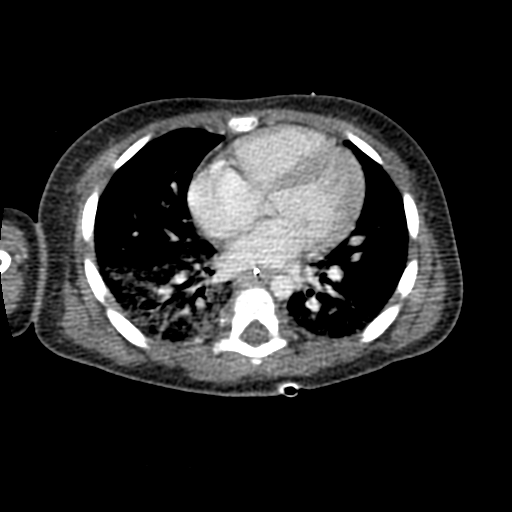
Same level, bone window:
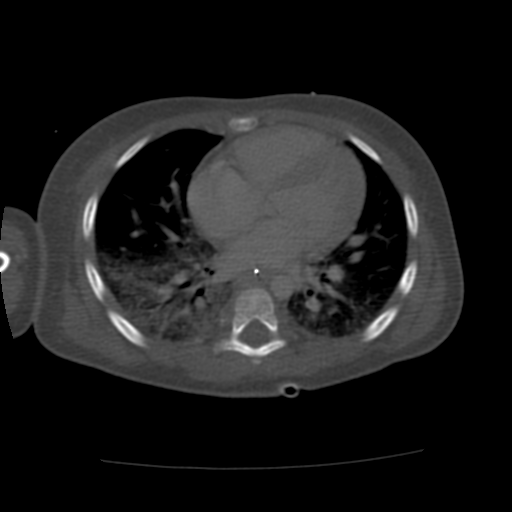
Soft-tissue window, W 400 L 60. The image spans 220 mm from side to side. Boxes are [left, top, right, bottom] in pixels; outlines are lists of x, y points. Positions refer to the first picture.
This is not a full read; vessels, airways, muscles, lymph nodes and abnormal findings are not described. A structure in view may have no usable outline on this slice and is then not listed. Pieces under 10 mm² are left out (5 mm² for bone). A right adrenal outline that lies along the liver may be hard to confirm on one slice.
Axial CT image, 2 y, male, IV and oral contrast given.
Structures:
- Right lung: outline 182,128 204,130 221,139 191,174 185,193 187,216 181,219 189,227 188,233 181,239 168,229 164,231 173,250 166,261 176,263 183,257 191,257 201,264 200,277 196,280 199,286 230,280 236,289 228,311 219,319 217,329 211,335 180,345 160,345 146,337 125,316 124,294 105,278 104,268 115,262 96,249 96,213 102,194 121,167 148,143 with a hole 190,280 192,284 181,298 170,301 159,291 161,287 173,289 with a hole 168,330 177,331 182,337 172,342 164,337
- Heart: outline 276,125 313,128 345,146 361,168 363,202 351,229 321,257 293,264 264,265 230,257 212,245 194,221 187,195 202,167 223,147 251,130
- Spinal canal: [242, 321, 267, 345]
- Esophagus: [246, 267, 268, 284]
- Left lung: outline 355,149 381,167 401,198 407,230 405,263 392,292 374,314 368,314 359,321 347,320 345,332 340,335 333,335 326,328 323,333 316,334 296,322 288,311 287,303 291,296 299,294 304,305 317,312 321,306 317,294 324,290 331,292 332,284 340,284 346,276 342,265 332,261 332,253 342,245 355,248 367,237 364,233 355,233 366,198 366,175 with a hole 354,251 362,251 363,254 359,261 351,263 348,258
- Skeleton: [0, 250, 10, 272]; [81, 192, 97, 240]; [85, 259, 106, 301]; outline 109,309 112,309 120,314 135,327 145,339 146,346 137,345 127,339 110,321 107,314; outline 147,136 148,139 139,149 121,165 118,167 114,167 115,162 126,150 137,141; outline 255,287 268,294 271,300 270,304 274,310 273,313 278,321 277,335 285,341 285,344 279,349 260,357 259,363 254,363 251,357 236,351 214,350 217,344 230,336 236,299 242,291 with a hole 255,318 269,330 273,337 266,343 252,347 241,341 238,336 247,324; [229, 117, 255, 131]; outline 348,133 356,136 365,142 375,151 379,156 381,162 372,158 356,145 349,138; outline 393,306 397,306 398,311 388,326 373,339 363,341 363,334 367,327 381,313; [398, 260, 417, 296]; [404, 194, 418, 237]
- Outer skin contour: outline 284,94 331,95 370,106 404,129 428,158 447,203 462,275 462,300 457,319 437,345 419,355 338,383 270,396 232,397 143,383 67,359 12,323 1,305 1,217 36,204 55,165 83,133 120,110 153,100